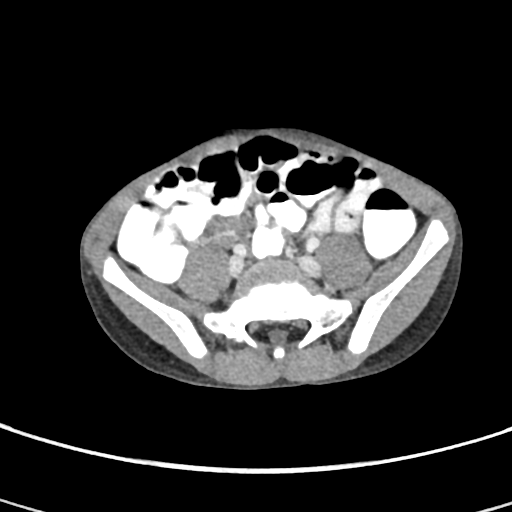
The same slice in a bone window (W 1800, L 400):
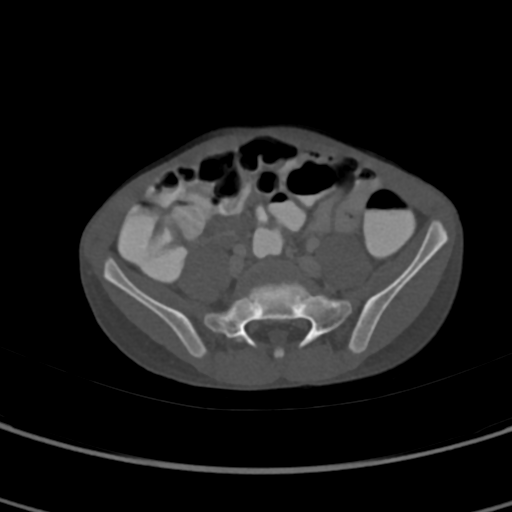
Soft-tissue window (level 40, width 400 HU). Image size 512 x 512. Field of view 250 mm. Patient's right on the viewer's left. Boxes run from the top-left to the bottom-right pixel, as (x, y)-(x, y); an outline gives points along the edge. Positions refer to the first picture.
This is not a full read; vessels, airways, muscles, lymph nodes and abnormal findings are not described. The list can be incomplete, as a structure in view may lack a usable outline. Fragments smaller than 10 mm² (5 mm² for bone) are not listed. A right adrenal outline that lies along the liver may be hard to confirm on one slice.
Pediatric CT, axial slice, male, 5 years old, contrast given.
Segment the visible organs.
- Large intestine: outline (175, 165) (194, 168) (212, 214) (200, 237) (187, 251) (179, 278) (164, 284) (147, 277) (122, 259) (117, 251) (117, 241) (128, 209) (159, 173); outline (342, 155) (351, 156) (375, 170) (377, 175) (370, 180) (358, 179) (354, 189) (346, 196) (338, 191) (322, 198) (283, 253) (278, 256) (256, 257) (251, 247) (253, 232) (261, 224) (270, 224) (265, 203) (284, 186) (286, 171) (305, 158) (334, 162); outline (380, 187) (389, 188) (399, 194) (411, 207) (416, 220) (415, 231) (409, 240) (393, 254) (382, 260) (376, 259) (369, 253) (362, 234) (366, 200) (373, 191); 37.9 cm²
- Small intestine: outline (257, 133) (268, 133) (328, 152) (334, 160) (303, 157) (288, 167) (283, 173) (282, 186) (264, 201) (269, 223) (256, 225) (246, 242) (236, 242) (226, 249) (205, 235) (214, 212) (193, 162) (208, 152) (232, 146); outline (378, 176) (381, 177) (383, 185) (376, 187) (366, 197) (363, 203) (361, 225) (356, 233) (313, 232) (303, 237) (299, 236) (313, 210) (322, 200) (336, 193) (348, 197) (356, 188) (359, 180) (368, 182); 24.1 cm²
- Bones: outline (109, 257) (114, 260) (126, 277) (137, 288) (155, 300) (180, 311) (186, 316) (206, 349) (206, 352) (200, 358) (190, 354) (175, 332) (157, 314) (104, 278) (104, 262); outline (283, 281) (296, 281) (313, 296) (321, 294) (329, 299) (347, 300) (351, 305) (351, 312) (335, 328) (302, 347) (298, 345) (312, 326) (311, 322) (304, 318) (249, 321) (244, 329) (255, 342) (255, 347) (245, 340) (238, 341) (224, 333) (213, 331) (204, 323) (207, 313) (227, 311) (252, 288); (274, 348)-(283, 357); outline (433, 220) (441, 222) (447, 232) (448, 240) (393, 297) (382, 312) (366, 348) (359, 353) (352, 352) (348, 344) (364, 304) (371, 296) (389, 285) (410, 264)
- Skin surface: outline (228, 128) (253, 131) (299, 128) (322, 134) (412, 174) (438, 190) (451, 203) (463, 240) (459, 281) (445, 318) (418, 351) (388, 369) (349, 381) (275, 389) (222, 389) (185, 383) (155, 373) (114, 344) (95, 317) (82, 283) (80, 244) (86, 227) (100, 207) (131, 178) (199, 138)